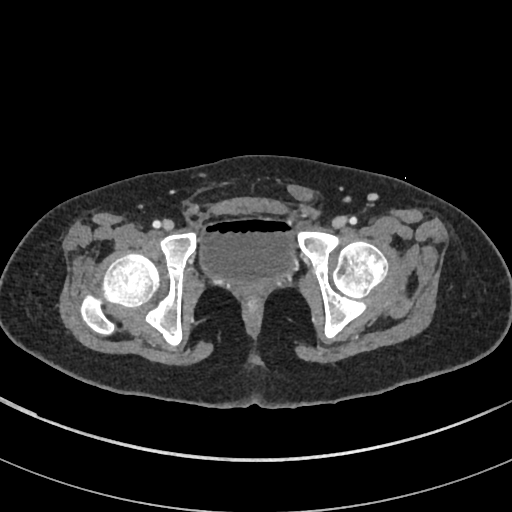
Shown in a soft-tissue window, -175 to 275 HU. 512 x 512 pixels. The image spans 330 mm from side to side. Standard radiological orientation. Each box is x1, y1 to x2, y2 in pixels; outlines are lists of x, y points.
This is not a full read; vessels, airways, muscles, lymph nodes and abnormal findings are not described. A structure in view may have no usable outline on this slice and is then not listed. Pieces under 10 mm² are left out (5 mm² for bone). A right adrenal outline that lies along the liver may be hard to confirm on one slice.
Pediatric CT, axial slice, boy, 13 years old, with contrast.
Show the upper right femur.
Outline [88, 295, 99, 300, 99, 305, 102, 314, 114, 326, 112, 332, 107, 334, 100, 333, 91, 328, 84, 319, 81, 312, 81, 305, 84, 298]; x1=103 y1=254 x2=158 y2=307.
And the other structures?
Bladder: outline [239, 218, 279, 219, 292, 226, 297, 261, 286, 276, 268, 283, 243, 284, 205, 273, 200, 265, 202, 229, 211, 222]
Rectum: x1=245 y1=294 x2=260 y2=314
Gonad: x1=287 y1=185 x2=312 y2=200
Head of the left femur: x1=333 y1=242 x2=387 y2=297
Remaining bones: outline [185, 233, 193, 233, 196, 243, 195, 249, 185, 261, 182, 272, 180, 305, 182, 338, 176, 345, 172, 345, 156, 328, 146, 321, 146, 316, 159, 305, 170, 290, 168, 266, 160, 243, 170, 235]; outline [306, 231, 323, 232, 338, 239, 338, 243, 328, 254, 327, 259, 329, 286, 340, 296, 362, 302, 365, 305, 363, 311, 349, 321, 333, 337, 327, 337, 324, 332, 325, 308, 315, 267, 298, 243, 298, 234]
Body surface (skin): outline [251, 154, 306, 158, 390, 176, 416, 186, 463, 212, 486, 234, 510, 267, 510, 331, 482, 359, 456, 371, 378, 395, 294, 409, 253, 406, 212, 409, 112, 393, 53, 369, 1, 332, 1, 268, 27, 232, 50, 210, 70, 198, 134, 176]